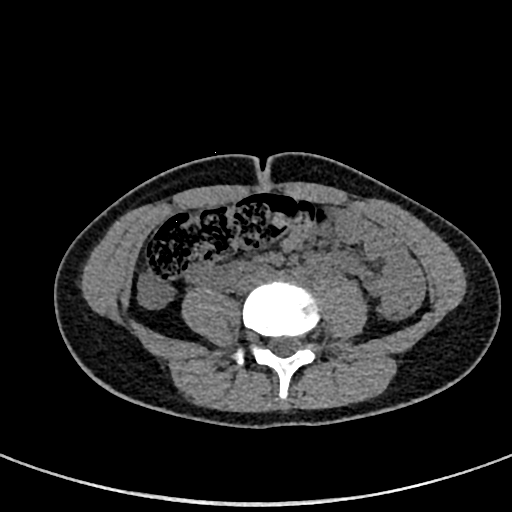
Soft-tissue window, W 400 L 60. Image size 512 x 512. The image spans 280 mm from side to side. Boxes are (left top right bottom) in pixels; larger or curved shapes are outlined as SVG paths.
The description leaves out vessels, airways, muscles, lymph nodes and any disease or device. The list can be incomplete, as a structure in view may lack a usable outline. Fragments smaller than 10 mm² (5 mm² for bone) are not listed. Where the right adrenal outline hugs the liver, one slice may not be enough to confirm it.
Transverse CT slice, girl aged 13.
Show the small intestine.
Outline M331 206L372 219L402 242L421 272L423 293L410 299L383 301L351 275L308 267L296 251L281 265L254 267L226 289L185 282L188 274L198 268L273 250L297 229L324 226L332 217Z.
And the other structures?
Large intestine: outline M255 191L277 192L321 204L327 208L329 217L316 226L296 227L264 249L191 268L172 283L179 293L162 309H148L137 302L135 285L145 268L144 246L157 225L178 211L228 204Z; outline M421 296L423 297L421 305L412 315L407 318L392 321L382 317L377 311L378 306L381 304H401L410 302Z
Bones: (235 350 242 363); outline M273 282H282L301 288L314 300L315 312L318 316L314 326L297 335L274 336L264 335L245 325L243 311L247 298L256 288Z; outline M255 348L269 350L279 358H288L297 351L306 349L312 352L314 356L310 362L302 364L293 372L289 379L287 394L285 397H281L280 380L277 372L269 365L258 363L254 354Z
Skin surface: outline M283 152L316 154L359 170L445 218L479 247L495 274L501 305L497 330L478 363L443 391L393 411L325 425L267 428L230 427L169 415L122 399L92 380L68 350L54 309L58 267L74 239L125 193L170 168L223 154L267 157Z